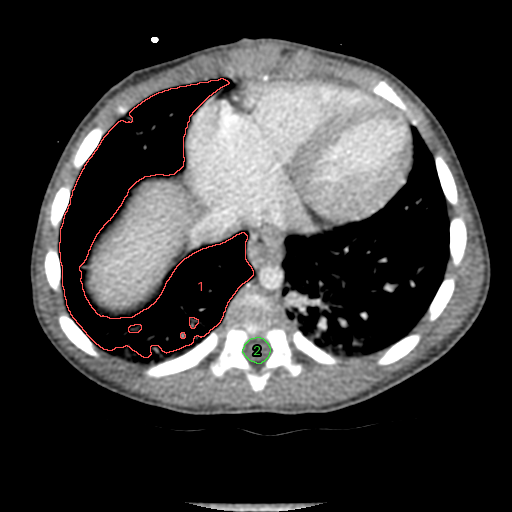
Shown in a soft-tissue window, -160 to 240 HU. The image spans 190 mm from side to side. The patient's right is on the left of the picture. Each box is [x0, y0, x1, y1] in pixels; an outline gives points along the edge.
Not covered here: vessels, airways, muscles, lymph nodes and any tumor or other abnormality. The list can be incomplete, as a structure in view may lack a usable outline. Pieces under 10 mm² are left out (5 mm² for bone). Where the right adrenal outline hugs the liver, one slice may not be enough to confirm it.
CT, axial slice, boy, younger than 2 years, IV and oral contrast given.
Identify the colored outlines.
1: right lung
2: spinal canal
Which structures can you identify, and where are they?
Right lung: outline 220,78 229,83 210,95 189,117 183,137 183,166 174,174 145,176 128,190 121,205 96,235 79,267 80,280 86,298 98,314 110,318 131,317 156,300 184,258 241,232 247,235 245,258 253,275 229,300 220,322 204,336 195,336 189,345 166,353 152,345 148,357 126,345 112,350 103,349 70,314 62,286 60,228 72,190 103,137 118,121 130,122 129,112 134,107 158,92
Liver: outline 149,182 168,183 181,188 191,200 190,223 182,244 151,292 131,306 109,308 97,300 89,283 93,256 134,194
Heart: outline 274,79 349,87 372,94 397,109 411,131 409,174 383,205 356,221 307,233 285,231 271,225 248,225 198,239 196,234 208,208 186,179 185,138 190,120 205,101 222,90
Spinal canal: [242, 337, 270, 363]
Esophagus: [247, 232, 285, 267]
Left lung: outline 415,131 433,158 445,199 449,251 443,278 425,312 405,335 376,351 348,354 328,343 324,337 328,329 325,314 329,310 328,303 320,295 310,296 299,291 287,280 282,264 286,242 289,238 323,234 359,222 380,210 406,183 413,163; [300, 308, 319, 331]
Bones: [45, 251, 60, 288]; [50, 188, 69, 224]; [60, 316, 95, 355]; [74, 129, 101, 166]; outline 213,333 217,336 216,344 195,365 182,371 167,375 157,376 150,373 150,371 153,368 170,360 178,358 192,350; outline 230,330 240,330 246,334 247,337 243,343 241,353 246,360 248,366 246,369 230,367 225,369 221,374 217,374 213,370 213,367 220,360 220,356 224,349 227,338 226,335; [248, 374, 268, 391]; outline 272,330 282,330 284,332 290,351 290,363 295,367 299,367 299,370 296,374 292,373 285,365 278,365 275,367 267,366 266,363 274,350 266,336; [293, 332, 333, 363]; [374, 81, 404, 108]; [380, 336, 418, 364]; [430, 280, 453, 319]; [436, 158, 457, 203]; [450, 219, 466, 263]
Skin surface: outline 252,38 289,40 354,56 383,68 407,85 426,105 445,134 465,176 485,233 489,255 488,289 477,317 463,336 445,354 413,376 370,399 336,411 305,415 192,415 136,401 103,387 77,370 53,345 34,307 31,258 42,203 62,153 94,105 113,86 139,70 219,44